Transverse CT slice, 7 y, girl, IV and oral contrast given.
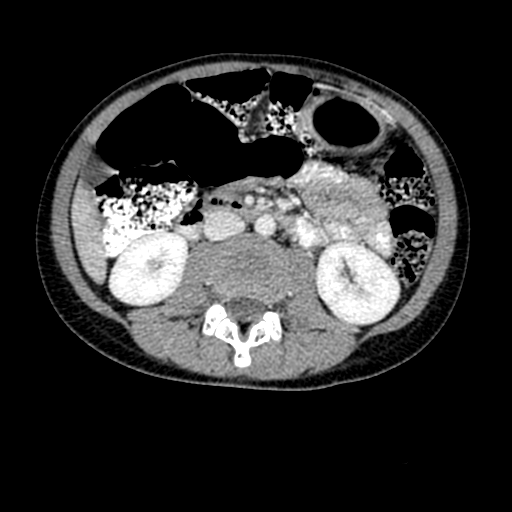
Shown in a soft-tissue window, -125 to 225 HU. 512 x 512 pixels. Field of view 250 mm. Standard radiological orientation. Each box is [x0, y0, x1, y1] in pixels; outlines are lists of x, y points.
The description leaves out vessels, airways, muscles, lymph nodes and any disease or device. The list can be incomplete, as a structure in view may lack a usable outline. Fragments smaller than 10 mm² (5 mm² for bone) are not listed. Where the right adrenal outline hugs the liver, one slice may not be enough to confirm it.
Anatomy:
- Liver: [71, 180, 107, 283]
- Gallbladder: [83, 158, 109, 182]
- Stomach: outline 330,97 348,98 364,106 379,124 380,132 377,138 371,143 356,148 338,147 324,141 314,127 312,111 319,103
- Duodenum: outline 204,195 225,195 242,198 245,202 245,209 242,212 228,210 212,211 204,218 201,223 199,236 196,239 193,239 188,237 182,231 181,220 190,203 196,198
- Small intestine: outline 314,160 336,166 342,172 357,173 372,183 392,239 387,258 358,240 337,241 320,251 310,251 298,247 289,238 276,215 276,201 285,183 301,174
- Large intestine: outline 241,69 297,74 311,78 319,85 320,97 309,107 306,115 316,142 310,163 290,176 251,175 213,185 200,184 175,227 141,233 113,255 108,255 104,248 96,188 112,176 114,167 96,148 99,135 125,108 152,90 174,82; outline 401,140 411,144 425,163 435,188 438,206 437,228 431,250 421,272 407,291 391,265 396,240 387,206 378,191 384,165 394,146
- Right kidney: outline 155,232 172,233 185,242 186,258 179,280 170,293 156,301 147,304 129,303 112,288 111,276 114,263 130,244 146,234
- Left kidney: outline 342,243 360,244 375,252 389,267 397,282 397,294 393,304 370,323 361,323 338,315 322,301 318,266 326,249
- Bones: outline 216,305 221,306 226,313 226,317 235,324 238,339 241,342 245,343 248,340 253,326 262,320 264,314 267,312 277,314 281,330 277,332 279,338 276,340 270,337 267,341 255,346 250,346 248,349 250,357 249,364 243,367 237,366 234,361 236,354 235,348 230,343 217,337 214,332 209,335 203,331 206,315 209,309
- Skin surface: outline 222,53 302,56 349,68 402,95 441,136 457,166 467,197 469,253 463,284 449,317 435,337 407,361 367,379 304,391 185,383 148,375 109,359 73,333 53,308 37,265 36,218 46,177 61,146 88,112 127,82 183,60